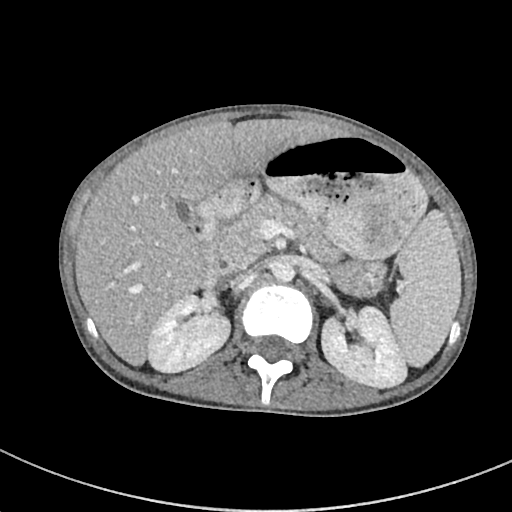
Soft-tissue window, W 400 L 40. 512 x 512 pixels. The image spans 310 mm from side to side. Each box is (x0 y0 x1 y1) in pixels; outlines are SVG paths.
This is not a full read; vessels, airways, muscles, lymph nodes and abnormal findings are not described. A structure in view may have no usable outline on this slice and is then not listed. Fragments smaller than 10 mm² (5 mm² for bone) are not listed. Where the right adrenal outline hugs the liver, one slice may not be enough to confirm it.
Axial CT image, 15-year-old female, with contrast.
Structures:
Liver: outline M254 119L307 121L340 131L292 141L226 175L196 200L177 197L171 202L177 223L189 231L199 248L203 260L201 281L195 290L174 300L155 319L147 333L143 362L138 365L128 363L99 331L76 282V237L94 192L122 159L152 142L196 126L228 121L233 129L241 121Z
Right kidney: outline M189 294L200 299L201 315L212 312L227 318L230 323L229 334L219 348L192 367L179 372L160 371L148 360L147 345L150 332L159 317L172 304Z
Gallbladder: (173 199 193 225)
Duodenum: (190 220 218 291)
Stomach: outline M330 135L362 136L380 144L410 168L427 193L428 204L423 216L406 241L389 257L368 260L347 254L321 231L304 210L267 190L227 224H221L214 218L196 216V202L230 175L292 144Z
Pancreas: outline M267 192L305 213L318 231L342 253V258L335 262L318 261L290 227L279 219L268 217L262 219L258 225V235L265 244L266 251L240 270L229 275H221L219 229L234 223Z
Spinal canal: (262 340 282 360)
Left kidney: outline M366 306L379 309L385 316L404 360L407 373L397 385L380 388L354 381L331 365L324 355L322 327L330 318H336L342 323L348 343L364 342L355 327V319L358 312Z
Small intestine: (328 259 387 297)
Spleen: outline M433 209L444 215L453 236L460 266V298L456 315L443 341L425 363L416 367L408 364L402 354L392 327L390 309L406 286L399 267L400 254Z
Bones: (88 319 97 335); outline M272 285L297 290L307 300L311 310V327L303 341L295 343L276 333L254 336L246 331L242 318L252 294L265 286Z; outline M254 354H257L262 357L269 364H274L280 360H287L292 364V369L289 372L282 374L274 382L271 388L269 401L267 403H264L262 401V379L258 371L255 368H252L248 365V360Z; (450 323 459 342)
Skin surface: outline M240 104L308 106L360 122L422 160L457 202L475 250L477 283L473 312L455 361L434 385L417 397L385 409L334 417L200 407L128 389L106 374L84 348L68 310L58 264L60 229L74 192L105 158L143 133L194 112Z